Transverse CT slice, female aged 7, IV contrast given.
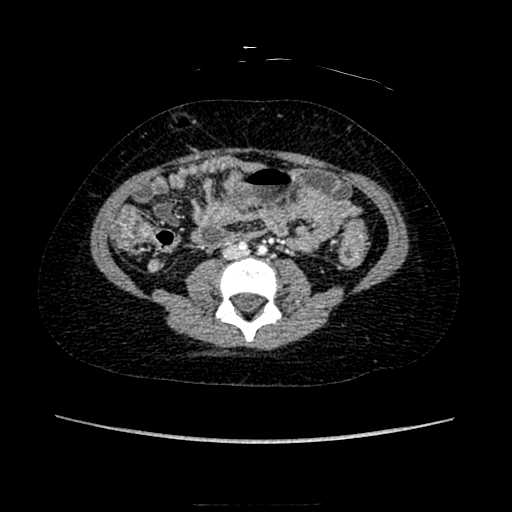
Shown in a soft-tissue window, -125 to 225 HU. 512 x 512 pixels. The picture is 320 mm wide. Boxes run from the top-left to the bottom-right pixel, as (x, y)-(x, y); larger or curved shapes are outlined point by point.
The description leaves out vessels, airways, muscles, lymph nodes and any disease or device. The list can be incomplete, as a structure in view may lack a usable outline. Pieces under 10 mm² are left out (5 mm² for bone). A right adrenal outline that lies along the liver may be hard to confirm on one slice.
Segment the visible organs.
Small intestine: outline (219, 155) (228, 155) (244, 161) (256, 162) (260, 164) (261, 167) (248, 172) (243, 171) (243, 175) (232, 183) (227, 190) (224, 189) (222, 184) (229, 175) (229, 171) (213, 174) (206, 172) (199, 177) (190, 174) (186, 178) (185, 186) (182, 189) (170, 188) (167, 193) (160, 193) (146, 203) (138, 203) (132, 197) (132, 193) (137, 188) (146, 184) (155, 176) (165, 178) (169, 173) (175, 173) (182, 166) (187, 164) (196, 165); (148, 258)-(160, 271); (151, 228)-(179, 252); (152, 202)-(178, 226); outline (298, 168) (324, 170) (344, 180) (351, 186) (349, 200) (360, 207) (359, 212) (348, 217) (318, 249) (311, 253) (295, 251) (284, 238) (271, 231) (258, 237) (231, 241) (209, 253) (193, 243) (192, 233) (198, 224) (191, 199) (195, 198) (199, 207) (204, 207) (206, 199) (202, 185) (205, 179) (213, 182) (211, 192) (216, 202) (251, 211) (293, 200) (301, 186) (292, 174) (292, 170)
Large intestine: (112, 204)-(150, 250); (229, 168)-(294, 207); (338, 218)-(368, 267)
Skeleton: outline (253, 260) (263, 262) (273, 271) (275, 290) (272, 297) (270, 299) (256, 292) (242, 291) (230, 295) (227, 300) (233, 306) (235, 313) (245, 322) (249, 323) (258, 318) (264, 312) (265, 306) (270, 302) (278, 310) (280, 317) (273, 323) (260, 326) (255, 331) (253, 338) (248, 341) (239, 327) (232, 323) (223, 322) (216, 313) (224, 301) (220, 284) (225, 269) (232, 264)
Outer skin contour: outline (218, 98) (293, 99) (327, 106) (376, 136) (409, 168) (445, 223) (459, 270) (459, 294) (453, 318) (443, 336) (426, 354) (402, 367) (375, 371) (332, 385) (194, 385) (110, 373) (75, 359) (52, 338) (38, 307) (38, 272) (48, 238) (81, 183) (120, 139) (147, 119) (181, 104)